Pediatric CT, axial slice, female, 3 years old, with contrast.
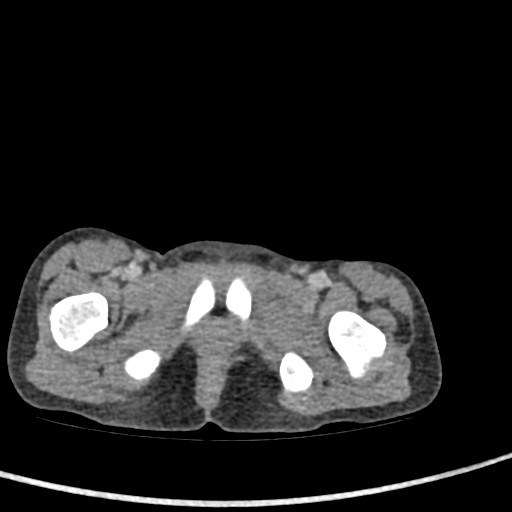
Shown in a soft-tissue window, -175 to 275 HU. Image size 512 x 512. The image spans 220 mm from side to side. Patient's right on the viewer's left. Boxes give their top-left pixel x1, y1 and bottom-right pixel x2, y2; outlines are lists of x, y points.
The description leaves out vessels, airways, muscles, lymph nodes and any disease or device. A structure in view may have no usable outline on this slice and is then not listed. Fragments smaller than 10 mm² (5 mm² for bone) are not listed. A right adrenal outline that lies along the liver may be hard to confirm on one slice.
Anatomy:
[{"structure": "rectum", "location": ["x1=203 y1=354 x2=221 y2=379"]},
{"structure": "right proximal femur", "location": ["x1=50 y1=293 x2=107 y2=350"]},
{"structure": "left proximal femur", "location": ["x1=329 y1=312 x2=385 y2=377"]},
{"structure": "other bones", "location": ["x1=125 y1=350 x2=159 y2=379", "outline [204, 279, 209, 280, 213, 288, 213, 305, 197, 321, 187, 326, 185, 324, 186, 315, 188, 312, 192, 296]", "x1=226 y1=278 x2=251 y2=319", "x1=280 y1=353 x2=312 y2=391"]},
{"structure": "outer skin contour", "location": ["outline [81, 228, 107, 230, 159, 249, 196, 241, 229, 241, 257, 245, 301, 259, 367, 260, 390, 265, 412, 281, 427, 307, 441, 364, 438, 389, 421, 410, 392, 423, 376, 426, 343, 424, 276, 434, 244, 434, 216, 428, 181, 432, 127, 429, 35, 407, 18, 393, 5, 362, 16, 304, 26, 274, 39, 253, 62, 234]"]}]